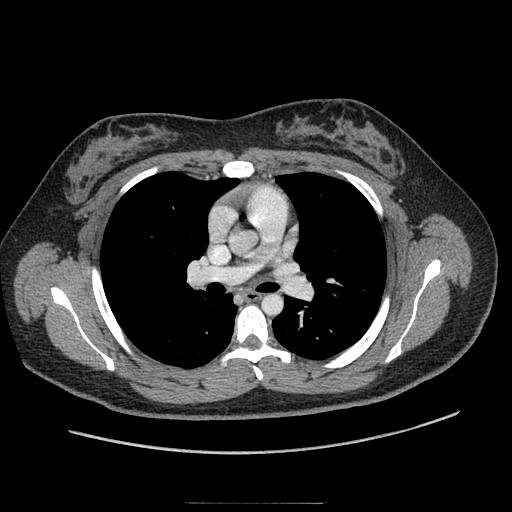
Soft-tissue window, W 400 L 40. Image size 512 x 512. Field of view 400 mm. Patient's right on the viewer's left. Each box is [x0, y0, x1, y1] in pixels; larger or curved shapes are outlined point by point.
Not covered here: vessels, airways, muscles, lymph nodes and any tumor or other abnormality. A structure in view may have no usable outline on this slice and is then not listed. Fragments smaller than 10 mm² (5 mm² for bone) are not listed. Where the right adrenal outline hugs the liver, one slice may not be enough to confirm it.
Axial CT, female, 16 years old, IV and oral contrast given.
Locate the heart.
Outline 248,180 263,180 282,189 292,202 298,219 297,240 289,259 277,269 259,275 240,273 222,264 213,253 209,240 208,218 213,204 225,192.
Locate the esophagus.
At [243, 292, 261, 302].
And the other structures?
Vertebral canal: [244, 336, 260, 349]
Right lung: outline 164,172 179,172 204,182 221,178 237,180 210,206 205,250 185,268 185,283 191,289 203,297 201,291 206,292 216,282 225,290 224,294 231,296 236,308 229,342 215,356 195,367 155,359 133,342 108,302 100,267 104,232 120,199 139,182
Left lung: outline 305,172 340,180 362,194 375,213 385,244 385,282 373,318 356,341 321,359 291,351 276,338 272,326 272,321 284,309 286,297 311,302 316,293 308,274 294,258 300,240 298,212 276,180 279,176 with a hole 327,277 333,277 345,286 327,284 with a hole 304,305 308,306 304,326 298,331 296,312
Right breast: outline 142,112 171,113 205,120 211,128 211,140 203,148 159,153 139,159 106,180 72,212 62,216 50,213 43,202 43,188 53,164 66,147 102,118
Left breast: outline 319,98 357,100 389,119 420,149 423,166 419,177 409,185 400,185 343,155 265,146 249,135 248,123 255,113
Bone: outline 53,287 59,288 65,294 71,304 72,309 77,316 79,326 82,331 89,341 99,351 112,360 113,369 108,369 106,362 102,356 83,337 72,313 65,306 56,303 53,300 51,294 51,289; outline 93,270 99,276 105,299 117,323 122,339 127,346 128,350 116,339 100,313 92,286; outline 153,168 156,169 154,173 140,179 124,191 122,190 122,188 137,175; [223, 161, 253, 177]; outline 263,345 266,345 275,350 287,352 290,356 289,361 283,361 279,356 273,355 265,355 255,362 244,357 225,359 226,356 235,349 242,348 247,349 249,351 258,351; [237, 306, 267, 342]; [253, 366, 262, 379]; outline 385,300 387,301 388,305 388,310 385,319 377,335 368,347 349,363 339,367 328,367 328,364 336,360 362,338 373,323 382,308 382,305; outline 340,172 350,174 365,182 375,194 381,207 381,212 379,212 366,196; outline 434,260 439,260 440,271 437,275 429,280 419,295 415,316 411,323 411,326 402,338 400,343 401,352 395,357 386,361 391,349 398,342 410,322 413,313 414,300 422,287 425,270 429,264
Body surface (skin): outline 316,98 357,100 383,114 405,131 467,193 485,218 497,253 495,292 479,334 457,361 399,395 368,405 290,417 212,421 157,419 120,413 73,395 28,368 14,338 2,296 0,241 52,163 75,137 95,122 119,114 160,112 223,119